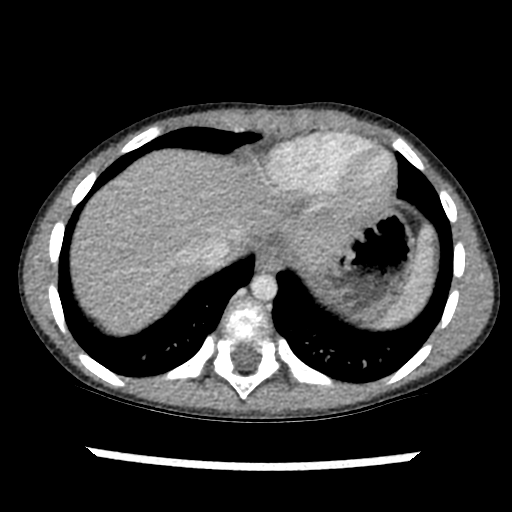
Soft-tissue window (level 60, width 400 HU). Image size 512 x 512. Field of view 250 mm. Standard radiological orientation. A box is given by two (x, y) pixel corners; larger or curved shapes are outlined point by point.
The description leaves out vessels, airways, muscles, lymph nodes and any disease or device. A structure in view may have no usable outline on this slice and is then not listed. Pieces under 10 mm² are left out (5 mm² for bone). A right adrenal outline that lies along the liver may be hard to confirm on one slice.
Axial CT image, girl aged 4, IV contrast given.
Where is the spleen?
Outline (425, 223) (431, 226) (434, 238) (433, 286) (425, 305) (417, 315) (400, 327) (383, 330) (362, 327) (360, 324) (364, 322) (375, 322) (382, 318) (401, 296) (416, 260) (419, 229).
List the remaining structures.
Right lung: outline (74, 216) (76, 219) (67, 246) (71, 301) (80, 317) (107, 338) (124, 339) (142, 333) (163, 319) (196, 286) (233, 264) (251, 258) (253, 271) (249, 280) (229, 297) (217, 324) (189, 358) (165, 371) (149, 375) (118, 373) (84, 349) (72, 334) (64, 315) (59, 291) (60, 258) (65, 233); outline (183, 128) (213, 128) (235, 134) (252, 132) (257, 138) (254, 141) (243, 143) (225, 152) (181, 146) (154, 148) (134, 159) (95, 190) (93, 189) (101, 174) (119, 158) (165, 134)
Liver: outline (163, 148) (233, 158) (262, 194) (282, 212) (322, 221) (360, 219) (318, 271) (305, 276) (289, 263) (278, 246) (260, 244) (198, 280) (139, 331) (129, 335) (110, 335) (88, 317) (76, 298) (70, 267) (72, 233) (86, 204) (98, 190) (136, 160)
Spinal canal: outline (241, 342) (254, 344) (261, 350) (261, 361) (259, 365) (251, 371) (243, 371) (238, 369) (234, 366) (231, 361) (230, 353) (232, 347) (235, 344)
Heart: outline (322, 130) (352, 131) (386, 146) (396, 162) (395, 192) (374, 209) (345, 218) (319, 218) (278, 207) (250, 174) (245, 164) (247, 149) (266, 136)
Esophagus: outline (267, 246) (276, 248) (281, 252) (283, 255) (283, 263) (274, 272) (259, 272) (256, 270) (255, 267) (257, 256) (259, 251) (263, 247)
Left lung: outline (398, 154) (427, 179) (439, 198) (451, 232) (451, 281) (437, 323) (402, 365) (377, 379) (349, 381) (303, 361) (276, 329) (272, 309) (279, 289) (277, 276) (280, 272) (289, 272) (319, 309) (359, 331) (386, 333) (400, 330) (423, 312) (434, 293) (440, 270) (440, 238) (434, 224) (416, 205) (399, 195)
Stomach: outline (383, 209) (398, 212) (411, 226) (415, 250) (409, 273) (393, 303) (379, 317) (362, 320) (342, 316) (314, 295) (306, 279) (327, 266) (359, 223)
Bones: outline (51, 285) (55, 288) (61, 304) (64, 331) (62, 331) (57, 324) (49, 303) (48, 291); outline (58, 222) (60, 222) (63, 225) (63, 237) (57, 259) (53, 262) (49, 256) (49, 239) (54, 226); (71, 172)-(95, 204); outline (81, 354) (86, 355) (110, 371) (123, 383) (123, 385) (111, 384) (91, 372) (81, 362) (79, 357); (122, 128)-(158, 152); outline (209, 336) (213, 340) (213, 351) (204, 362) (200, 372) (194, 377) (190, 376) (185, 378) (173, 379) (167, 378) (167, 375) (172, 370) (191, 359) (200, 350); outline (248, 303) (252, 308) (258, 307) (257, 314) (261, 314) (262, 320) (258, 322) (259, 325) (253, 328) (255, 334) (250, 339) (247, 337) (237, 339) (230, 345) (232, 349) (229, 355) (233, 366) (231, 371) (233, 374) (242, 377) (251, 376) (257, 372) (262, 358) (260, 351) (262, 346) (258, 343) (259, 340) (266, 340) (273, 344) (275, 348) (274, 357) (278, 367) (242, 398) (236, 389) (215, 370) (214, 361) (218, 354) (218, 342) (233, 337) (233, 333) (228, 331) (226, 326) (229, 322) (229, 317) (235, 310) (246, 308); outline (281, 339) (286, 342) (291, 352) (301, 362) (328, 378) (330, 384) (322, 385) (299, 381) (294, 376) (290, 366) (282, 359) (279, 353) (278, 347) (279, 341); outline (427, 345) (431, 346) (429, 353) (416, 367) (402, 378) (394, 382) (388, 383) (390, 379) (411, 358) (424, 346); (393, 138)-(423, 169); (440, 191)-(456, 221); (441, 290)-(458, 327); (454, 243)-(465, 276)
Skin surface: outline (215, 102) (347, 104) (384, 116) (417, 137) (467, 195) (493, 253) (499, 280) (499, 304) (494, 323) (481, 345) (442, 378) (396, 400) (339, 417) (309, 421) (251, 423) (172, 415) (126, 403) (72, 375) (36, 333) (20, 297) (20, 255) (38, 210) (77, 162) (117, 132) (166, 110)